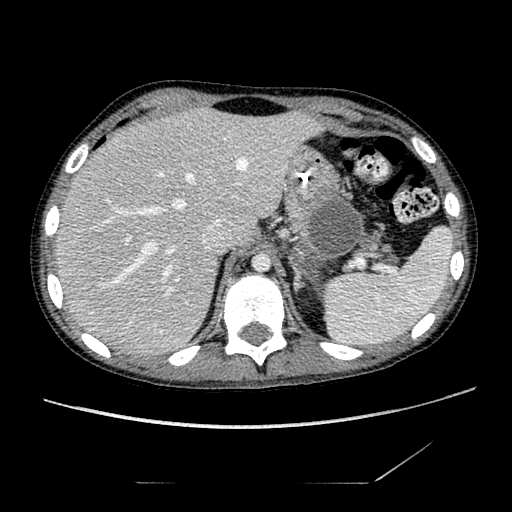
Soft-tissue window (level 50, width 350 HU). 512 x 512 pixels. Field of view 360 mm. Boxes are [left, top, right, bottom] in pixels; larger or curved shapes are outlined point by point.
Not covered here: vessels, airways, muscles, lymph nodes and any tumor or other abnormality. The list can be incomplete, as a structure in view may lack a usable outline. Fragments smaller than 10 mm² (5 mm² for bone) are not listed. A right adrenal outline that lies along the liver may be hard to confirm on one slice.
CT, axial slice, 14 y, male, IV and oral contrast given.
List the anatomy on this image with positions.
[{"structure": "liver", "location": ["outline 195,107 208,107 246,117 299,111 317,120 320,129 317,135 300,144 291,156 278,205 272,214 257,220 255,241 217,256 209,303 194,334 180,347 167,353 129,355 87,332 70,312 56,263 62,208 76,175 112,136 131,126"]},
{"structure": "spinal canal", "location": ["[242, 324, 270, 343]"]},
{"structure": "stomach", "location": ["outline 303,146 309,146 321,154 335,168 340,180 340,187 336,195 317,202 307,216 306,237 309,243 306,243 293,231 286,215 284,201 290,165 298,150"]},
{"structure": "left adrenal gland", "location": ["outline 289,257 297,265 301,273 301,279 307,284 306,286 301,287 298,290 298,299 295,298 293,291 294,274 288,261"]},
{"structure": "pancreas", "location": ["outline 329,199 344,200 356,209 365,233 379,245 382,255 370,253 362,255 354,247 340,257 328,259 314,248 308,234 310,215 316,205"]},
{"structure": "spleen", "location": ["outline 439,225 451,230 451,254 442,290 423,316 397,337 382,343 359,345 332,339 325,328 323,313 328,281 352,272 381,277 394,274 426,235"]},
{"structure": "large intestine", "location": ["outline 381,135 401,140 409,153 405,161 408,164 417,161 426,169 431,185 439,196 438,208 431,215 408,224 400,223 390,216 387,204 370,187 349,175 346,165 339,157 340,149 335,145 336,141 362,140"]},
{"structure": "bones", "location": ["[45, 206, 59, 234]", "[47, 274, 62, 307]", "outline 82,145 85,145 87,147 87,154 85,159 76,170 72,172 67,171 66,166 68,160 72,154", "outline 84,333 87,333 100,341 107,348 109,356 107,357 101,355 87,346 81,337", "outline 194,345 198,346 199,348 190,360 178,366 170,362 169,358 173,354", "outline 248,276 259,276 271,281 279,290 283,306 281,335 286,343 283,347 270,352 261,364 246,353 229,354 225,349 229,341 224,319 226,296 235,283 with a hole 253,319 269,326 274,333 257,347 240,339 236,334 243,325", "outline 323,342 346,345 348,347 360,351 361,353 351,359 340,359 329,354 321,346 321,343", "outline 414,137 418,137 427,143 435,156 434,161 429,162 415,152 414,146 412,144 412,139", "outline 429,313 434,315 434,320 431,325 420,335 415,338 412,337 413,327", "[444, 193, 459, 215]", "[450, 252, 463, 279]"]},
{"structure": "skin surface", "location": ["outline 162,80 351,90 393,106 418,124 441,148 463,181 477,224 477,259 473,279 459,312 446,331 427,349 373,375 265,391 166,389 100,369 68,349 44,316 32,283 30,240 38,202 65,150 100,112 129,90"]}]